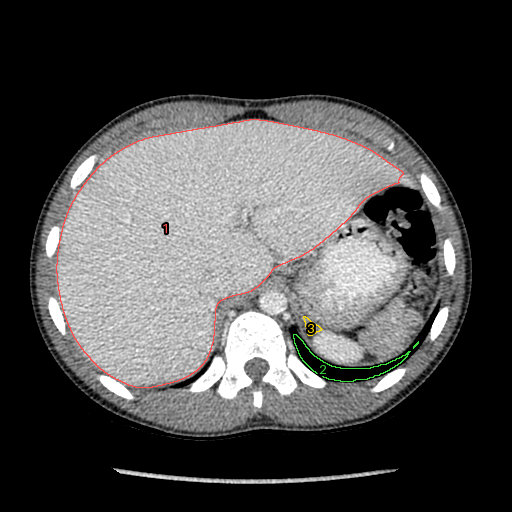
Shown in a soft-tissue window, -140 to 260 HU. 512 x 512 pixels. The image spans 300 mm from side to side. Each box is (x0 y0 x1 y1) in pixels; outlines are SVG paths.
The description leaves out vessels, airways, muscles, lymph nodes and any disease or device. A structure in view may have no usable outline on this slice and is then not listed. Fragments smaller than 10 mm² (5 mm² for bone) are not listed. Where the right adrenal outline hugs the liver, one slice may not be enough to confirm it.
Axial CT image, 12-year-old male, IV and oral contrast given.
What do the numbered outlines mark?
1: liver
2: left lung
3: left adrenal gland
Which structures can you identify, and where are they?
Spinal canal: outline M255 358L263 359L268 363L267 371L260 377H251L245 372L244 369V365L246 362Z. Left lung at outline M293 334H296L315 356L332 366L341 368H369L380 364H385L410 351L400 363L379 375H375L367 379L340 381L328 379L313 371L300 357L294 343Z; 5.2 cm². Liver at outline M249 119L273 121L345 138L372 150L403 174L398 183L367 197L344 223L313 249L275 267L251 291L221 300L215 309L211 349L196 371L177 381L152 387H135L115 379L100 369L80 347L68 326L60 301L57 252L62 226L72 201L100 164L138 140Z; 188.7 cm². Stomach at outline M356 217L370 221L383 231L404 254L409 269L396 290L361 321L351 327L331 328L313 319L301 307L295 286V270L301 260L322 247Z; 29.2 cm². Pancreas: outline M392 298L403 300L417 309L421 314V320L411 336L400 348L389 356L379 359L371 355L364 348L360 341V333L364 326Z; 8.3 cm². The large intestine is at outline M407 185L413 187L423 199L433 222L436 239L437 262L432 268L427 286L422 291H417L409 284L415 268L400 245L388 231L363 211L364 204L373 196L391 188Z; 14.1 cm². Left adrenal gland: (303 316 322 335). The left kidney is at outline M322 330H329L355 342L361 349V357L354 362H342L329 359L322 355L314 347L312 342L313 336Z; 4.0 cm². Bones: (46 227 59 255); outline M52 298L57 302L63 316L65 327L63 332L59 330L54 323L48 308L49 301Z; outline M90 157L93 158V165L91 170L80 183L73 186L72 177L74 173L80 165Z; outline M102 376H108L120 383L129 392L131 396L129 398H126L108 389L100 380Z; outline M248 312L271 318L281 331L285 354L294 356L320 378L323 385L312 387L292 371L296 385L289 393L282 394L264 380L269 364L265 359L256 356L249 359L243 367L250 383L239 389L233 397H223L219 393L218 380L203 391H194L193 384L207 371L214 359L225 360L230 325L236 318Z; (254 392 261 406); outline M395 370H402L403 375L389 387L377 391L375 389L377 384L385 376Z; outline M423 175L426 176L432 182L437 190L439 195V202L436 205L429 200L422 187L421 177Z; outline M444 308L447 310V318L440 332L433 338L431 336L432 325L438 313Z; (444 241 455 272). Skin surface: outline M181 94L232 98L323 94L354 100L396 122L422 148L442 175L457 203L469 241V302L457 336L444 358L412 393L390 411L367 423L327 433L260 430L224 439H181L133 423L104 409L79 389L53 358L36 323L30 295V254L44 201L70 159L105 124L144 102Z.